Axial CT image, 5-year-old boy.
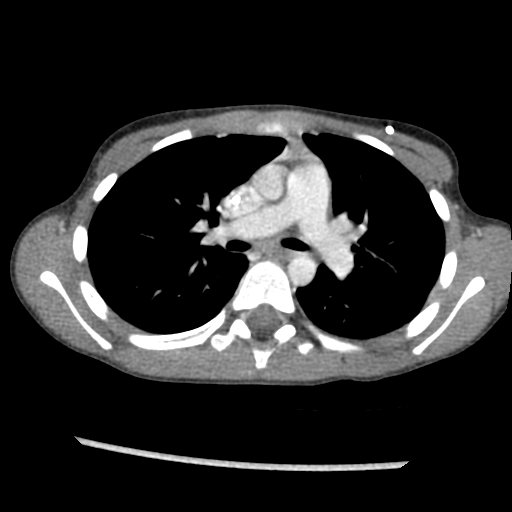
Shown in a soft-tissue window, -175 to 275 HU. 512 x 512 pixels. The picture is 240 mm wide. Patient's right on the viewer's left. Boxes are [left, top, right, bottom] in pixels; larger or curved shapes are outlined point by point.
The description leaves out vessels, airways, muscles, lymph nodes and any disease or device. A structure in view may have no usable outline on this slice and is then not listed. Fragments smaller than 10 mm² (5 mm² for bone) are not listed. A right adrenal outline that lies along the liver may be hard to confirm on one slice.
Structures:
[{"structure": "vertebral canal", "location": ["[247, 303, 279, 336]"]},
{"structure": "right lung", "location": ["outline 229,133 268,135 275,139 274,158 230,192 219,210 217,224 206,235 209,242 233,239 242,246 248,246 247,269 230,300 204,324 167,334 137,329 110,309 92,282 86,257 90,215 118,177 146,155 198,135"]},
{"structure": "left lung", "location": ["outline 322,133 357,140 399,162 423,186 443,226 441,266 422,306 407,322 373,337 348,337 321,328 308,317 296,294 299,288 313,280 321,265 342,281 355,266 352,247 368,229 365,221 356,223 344,212 336,214 333,210 330,174 304,140 307,134 316,136"]},
{"structure": "esophagus", "location": ["[262, 244, 281, 256]"]},
{"structure": "bone", "location": ["outline 44,271 50,271 56,276 80,317 97,334 110,344 111,346 109,348 106,349 102,347 79,322 63,296 56,289 44,283 40,279 40,275", "[72, 226, 87, 261]", "outline 83,281 87,282 96,291 104,302 106,306 106,316 104,319 95,314 85,300 80,287 80,283", "[93, 173, 116, 200]", "outline 222,311 224,311 224,319 221,325 203,342 192,346 156,350 142,348 130,340 130,336 132,335 169,335 193,330 206,324", "[152, 130, 191, 150]", "outline 237,319 243,320 250,331 250,336 248,338 244,338 236,334 230,343 223,349 216,349 211,343 212,337 216,334 224,336 226,335 230,331 230,327 233,322", "[232, 261, 293, 312]", "[253, 349, 271, 368]", "[260, 123, 281, 131]", "[274, 324, 295, 343]", "[298, 343, 312, 353]", "outline 311,326 322,335 346,344 350,344 352,346 355,346 357,349 340,351 336,349 327,348 324,346 317,335 310,329", "[357, 135, 393, 154]", "outline 434,302 438,303 438,310 433,319 422,331 416,335 409,337 407,335 407,328 409,324 415,317", "outline 477,276 480,276 484,280 483,287 468,298 460,306 450,322 439,335 429,343 420,353 414,353 414,348 429,337 443,324 452,312 467,285 473,278", "[430, 189, 449, 220]", "[440, 251, 457, 288]"]},
{"structure": "body surface (skin)", "location": ["outline 248,104 297,105 396,120 423,128 445,142 455,157 459,184 466,201 478,212 510,224 510,302 489,330 462,351 399,375 369,381 300,386 171,383 143,379 79,353 45,331 22,304 11,280 11,255 24,228 76,188 100,146 123,126 168,111"]}]